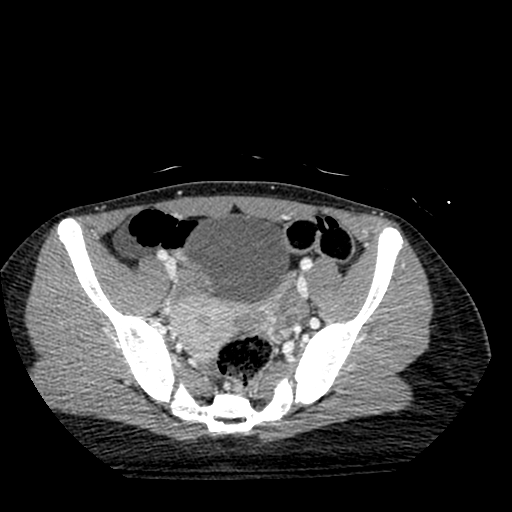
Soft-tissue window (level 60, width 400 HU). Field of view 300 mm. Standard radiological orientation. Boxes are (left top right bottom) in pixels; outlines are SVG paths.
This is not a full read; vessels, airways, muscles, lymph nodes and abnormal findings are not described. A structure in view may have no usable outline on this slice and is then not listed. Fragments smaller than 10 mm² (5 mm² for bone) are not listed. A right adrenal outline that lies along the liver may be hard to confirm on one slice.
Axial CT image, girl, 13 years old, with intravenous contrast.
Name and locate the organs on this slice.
| Organ or tissue | Where |
|---|---|
| Small bowel | outline M145 207L159 209L181 220L208 218L196 226L184 240L185 260L173 257L164 248H158L134 260L124 259L114 250L112 237L117 226L128 216Z |
| Large bowel | outline M315 213L330 214L351 234L354 241V252L348 260L340 262L318 253L295 255L289 251L283 234L284 224L296 218Z |
| Bladder | outline M230 214L272 222L282 233L288 254L287 267L275 287L258 301L220 297L209 275L185 251L186 240L196 228L204 222Z |
| Rectum | outline M246 330H255L266 334L272 342L273 354L266 370L253 383L238 391L220 375L216 367L217 351L233 335Z |
| Uterus with cervix | outline M195 294L248 304L266 300L270 306L268 327L275 331L290 328L291 334L283 342L276 343L266 331L243 329L231 335L216 349V358L211 365H201L191 357L170 330L173 305Z |
| Gonads | (178 261 214 294); (267 270 309 329) |
| Bone | outline M67 218L73 219L81 228L94 274L112 307L123 315L141 316L163 339L172 361L174 380L168 401L155 399L137 382L118 346L113 324L81 286L57 232L58 225Z; outline M284 378H287L288 382L291 383L293 397L289 409L279 419L265 420L253 425L246 432H211L204 422L183 419L172 411L171 403L175 399L174 396L181 383L200 407L210 406L217 394H230L240 395L249 402L255 411L260 412L272 400L275 388Z with a hole M214 416H244L246 420L238 424H224L216 421Z; outline M386 227L396 229L403 242L381 301L370 318L362 324L328 390L310 403L296 402L297 382L294 376L305 347L327 325L345 323L359 313L371 287L378 238Z |
| Body surface (skin) | outline M200 180L286 182L368 204L406 220L438 252L473 299L487 333L491 354L471 394L427 446L397 468L384 473L297 479H137L126 476L97 457L66 428L40 394L20 356L6 314L1 266L31 232L59 212L143 190Z |